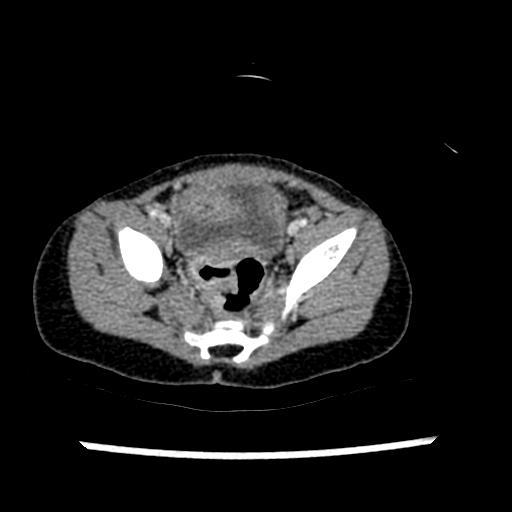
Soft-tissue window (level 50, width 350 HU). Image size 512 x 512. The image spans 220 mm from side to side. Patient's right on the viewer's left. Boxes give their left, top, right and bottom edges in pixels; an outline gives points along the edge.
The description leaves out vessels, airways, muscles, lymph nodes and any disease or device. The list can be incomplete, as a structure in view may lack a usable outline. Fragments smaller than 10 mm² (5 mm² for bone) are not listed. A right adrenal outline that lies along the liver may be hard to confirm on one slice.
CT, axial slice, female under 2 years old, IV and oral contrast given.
On this slice:
| Organ or tissue | Where |
|---|---|
| Urinary bladder | outline (255, 182) (266, 184) (273, 192) (272, 213) (280, 229) (279, 243) (275, 249) (267, 250) (250, 243) (226, 242) (193, 254) (183, 254) (178, 250) (176, 233) (191, 214) (213, 211) (219, 204) (222, 188) (226, 184); 9.4 cm² |
| Large intestine | outline (204, 256) (214, 263) (220, 263) (224, 260) (229, 260) (232, 264) (232, 279) (229, 282) (220, 282) (213, 285) (201, 285) (193, 280) (189, 276) (189, 265) (195, 258); 1.9 cm² |
| Rectum | outline (247, 256) (256, 257) (264, 261) (267, 265) (268, 276) (264, 288) (257, 300) (244, 313) (237, 316) (218, 317) (211, 311) (210, 301) (218, 294) (230, 293) (233, 290) (234, 264) (239, 259); 3.9 cm² |
| Bones | outline (126, 227) (143, 234) (157, 246) (161, 255) (162, 270) (155, 281) (148, 282) (137, 279) (131, 275) (125, 266) (120, 250) (119, 233); outline (224, 321) (239, 322) (242, 326) (239, 331) (248, 338) (253, 339) (258, 338) (264, 333) (264, 328) (267, 324) (270, 323) (273, 329) (265, 335) (268, 340) (267, 342) (254, 348) (247, 358) (240, 362) (236, 362) (233, 359) (244, 349) (244, 347) (239, 343) (218, 343) (208, 346) (206, 350) (209, 357) (203, 358) (201, 356) (201, 349) (197, 345) (190, 344) (184, 336) (186, 332) (201, 336) (215, 330) (217, 328) (217, 324); outline (352, 228) (355, 231) (354, 237) (336, 266) (324, 278) (302, 292) (287, 310) (287, 291) (292, 276) (302, 258) (326, 240) |
| Skin surface | outline (216, 152) (253, 152) (289, 160) (338, 182) (375, 212) (391, 233) (411, 284) (409, 320) (403, 335) (390, 350) (356, 367) (307, 381) (271, 389) (244, 389) (137, 381) (67, 357) (46, 343) (34, 317) (32, 286) (38, 261) (54, 231) (77, 210) (133, 180) (169, 164) |